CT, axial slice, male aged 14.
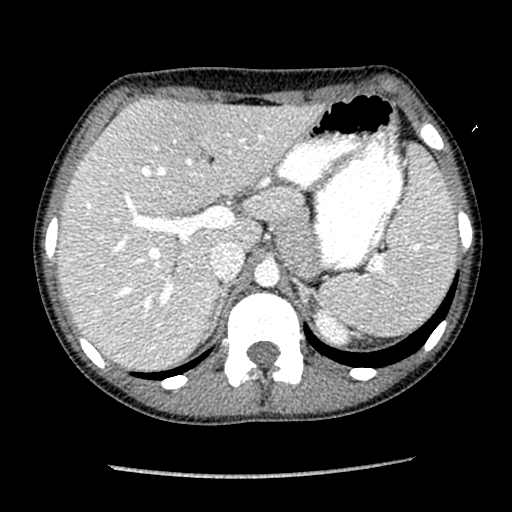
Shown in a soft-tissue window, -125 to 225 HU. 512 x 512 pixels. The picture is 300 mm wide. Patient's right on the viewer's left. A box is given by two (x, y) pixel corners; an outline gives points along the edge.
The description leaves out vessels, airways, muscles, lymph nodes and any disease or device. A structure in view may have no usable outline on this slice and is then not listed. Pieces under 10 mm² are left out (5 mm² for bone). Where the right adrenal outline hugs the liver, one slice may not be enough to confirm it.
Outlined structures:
Liver: outline (143, 98) (246, 106) (323, 105) (257, 181) (237, 193) (173, 219) (175, 235) (186, 240) (197, 230) (234, 225) (244, 201) (272, 186) (293, 186) (304, 198) (298, 209) (260, 223) (262, 233) (245, 252) (239, 274) (233, 281) (221, 283) (207, 329) (199, 343) (178, 363) (155, 370) (126, 368) (112, 361) (89, 341) (66, 305) (57, 267) (60, 213) (76, 168) (114, 117) (132, 102). The right lung is at outline (190, 364) (190, 366) (185, 370) (161, 379) (155, 379) (150, 376) (158, 372) (167, 372). Right adrenal at outline (227, 282) (230, 283) (228, 294) (216, 325) (213, 331) (210, 332) (218, 310) (221, 289) (223, 285). The vertebral canal is at (247, 341)-(280, 365). Stomach: outline (366, 91) (386, 96) (397, 111) (403, 172) (401, 194) (373, 255) (361, 265) (328, 271) (318, 257) (314, 191) (285, 180) (275, 181) (261, 189) (254, 186) (271, 172) (328, 107) (352, 94). The pancreas is at (267, 206)-(321, 278). Left adrenal: outline (291, 277) (297, 279) (313, 290) (318, 295) (328, 311) (327, 313) (324, 311) (313, 294) (307, 296) (306, 302) (304, 304) (296, 286) (291, 280). Left lung at outline (449, 294) (451, 294) (451, 300) (447, 311) (427, 338) (408, 355) (386, 365) (369, 367) (342, 363) (319, 351) (307, 337) (307, 333) (310, 332) (322, 344) (334, 350) (351, 354) (370, 354) (386, 350) (399, 344) (421, 328) (437, 312). Left kidney: outline (319, 315) (322, 315) (338, 324) (349, 335) (349, 341) (345, 344) (337, 344) (331, 341) (316, 324) (316, 320). Spleen at outline (412, 141) (430, 154) (445, 186) (456, 225) (457, 263) (444, 295) (415, 330) (402, 336) (375, 335) (356, 327) (332, 310) (323, 300) (320, 288) (328, 280) (346, 272) (365, 274) (375, 270) (391, 250) (387, 233) (408, 186) (408, 146). The bone is at (45, 218)-(57, 256); outline (81, 339) (86, 340) (98, 352) (104, 362) (103, 367) (98, 366) (88, 357) (82, 348) (80, 342); (161, 375)-(186, 389); outline (258, 293) (271, 294) (285, 300) (295, 312) (301, 335) (299, 351) (302, 355) (301, 376) (295, 384) (274, 378) (273, 373) (280, 369) (274, 363) (281, 352) (278, 345) (268, 340) (256, 341) (247, 348) (246, 355) (255, 364) (255, 367) (246, 373) (247, 378) (241, 380) (237, 386) (229, 382) (225, 372) (229, 344) (224, 339) (228, 338) (230, 313) (240, 301); (350, 368)-(375, 380); (421, 124)-(443, 149); (425, 322)-(445, 350); (458, 212)-(472, 247). Body surface (skin) at outline (361, 65) (392, 67) (416, 86) (450, 130) (471, 177) (481, 220) (481, 264) (466, 319) (442, 359) (414, 385) (388, 401) (359, 413) (320, 421) (183, 425) (139, 413) (98, 388) (76, 367) (56, 337) (42, 304) (33, 258) (34, 223) (44, 184) (62, 144) (87, 106) (111, 82) (136, 72) (195, 66) (318, 68).